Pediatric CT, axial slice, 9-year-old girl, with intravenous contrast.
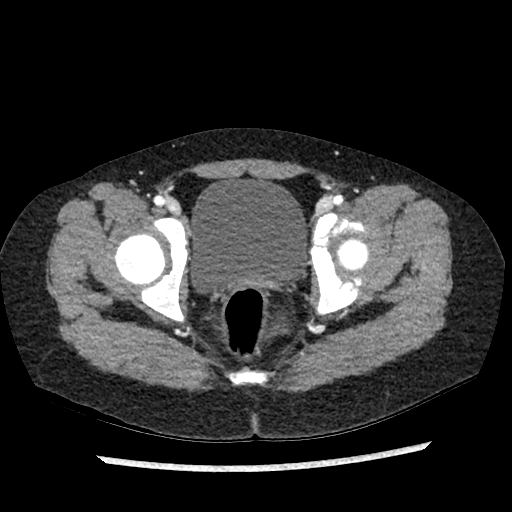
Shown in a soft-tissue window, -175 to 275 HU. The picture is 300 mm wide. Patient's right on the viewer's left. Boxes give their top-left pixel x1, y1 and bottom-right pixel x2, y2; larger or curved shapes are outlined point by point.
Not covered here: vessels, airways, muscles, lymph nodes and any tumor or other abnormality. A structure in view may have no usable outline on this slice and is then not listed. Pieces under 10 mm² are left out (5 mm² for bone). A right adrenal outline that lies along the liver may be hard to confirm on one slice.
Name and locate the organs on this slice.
Right femoral head at x1=116 y1=235 x2=163 y2=283. The urinary bladder is at outline [231, 179, 270, 182, 285, 189, 296, 200, 303, 215, 307, 242, 306, 267, 299, 277, 286, 281, 248, 279, 207, 293, 199, 293, 194, 288, 191, 260, 195, 204, 210, 185]. Rectum: outline [243, 286, 257, 288, 266, 297, 265, 315, 259, 343, 253, 356, 246, 361, 239, 360, 230, 353, 222, 330, 222, 308, 224, 303, 234, 290]. Uterus and cervix at x1=248 y1=281 x2=281 y2=290. The left femoral head is at x1=337 y1=238 x2=368 y2=269. Other bones at outline [161, 218, 173, 218, 179, 221, 183, 226, 185, 235, 187, 257, 178, 291, 178, 303, 183, 316, 181, 321, 155, 310, 141, 298, 142, 290, 155, 285, 172, 269, 170, 242, 154, 225, 154, 222]; x1=230 y1=371 x2=265 y2=383; outline [329, 213, 337, 216, 334, 227, 338, 227, 344, 219, 349, 222, 358, 222, 363, 227, 363, 231, 347, 228, 335, 235, 332, 233, 334, 229, 332, 227, 327, 234, 328, 241, 325, 246, 331, 256, 336, 275, 343, 284, 346, 282, 352, 283, 358, 293, 355, 299, 346, 306, 327, 313, 320, 313, 317, 309, 320, 292, 312, 263, 311, 249, 314, 246, 313, 237, 317, 221]; x1=354 y1=278 x2=361 y2=285. Skin surface: outline [221, 128, 283, 130, 360, 150, 405, 166, 470, 205, 492, 233, 503, 264, 495, 323, 476, 373, 461, 385, 382, 421, 336, 435, 293, 441, 253, 438, 211, 443, 174, 439, 77, 405, 41, 387, 26, 367, 1, 298, 1, 241, 18, 216, 45, 190, 101, 164, 168, 140].